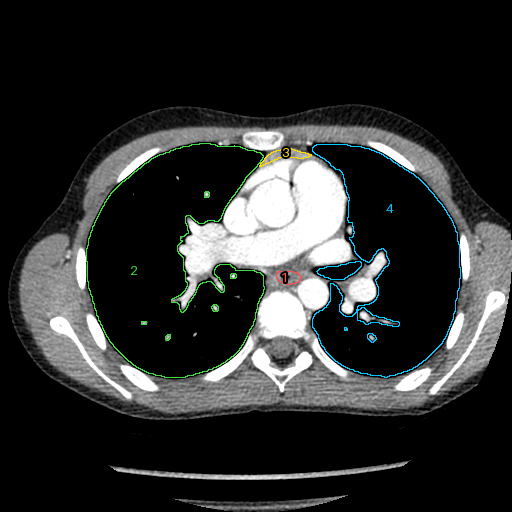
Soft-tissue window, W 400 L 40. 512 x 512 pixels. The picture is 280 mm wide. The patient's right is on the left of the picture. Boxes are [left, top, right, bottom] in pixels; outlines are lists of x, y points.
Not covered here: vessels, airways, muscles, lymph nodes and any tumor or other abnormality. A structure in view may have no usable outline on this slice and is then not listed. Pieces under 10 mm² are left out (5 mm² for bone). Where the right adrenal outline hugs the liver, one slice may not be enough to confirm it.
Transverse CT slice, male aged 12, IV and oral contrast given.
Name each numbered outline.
1: esophagus
2: right lung
3: thymus
4: left lung
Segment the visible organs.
Right lung: outline 199,143 240,146 260,152 263,157 245,178 218,221 198,223 189,215 185,217 188,233 180,237 182,241 177,250 183,257 187,286 171,301 177,302 182,312 198,285 206,281 211,281 222,292 224,286 214,274 219,264 230,264 236,270 260,272 264,289 253,325 233,356 207,371 185,377 164,377 136,367 109,341 96,315 88,288 86,248 104,202 122,181 159,154
Heart: outline 285,160 312,161 327,167 338,178 345,198 341,225 332,243 311,261 290,267 270,265 252,255 242,240 236,221 238,198 246,183 260,170
Thymus: outline 284,148 291,148 311,155 303,158 282,156 259,166 268,154 273,151
Vertebral canal: [269, 337, 293, 357]
Esophagus: [276, 271, 301, 284]
Left lung: outline 316,144 361,146 383,154 418,177 453,222 459,244 460,267 453,319 442,343 412,369 387,377 349,369 325,351 312,327 314,314 330,300 330,283 336,285 342,295 339,310 351,316 358,305 368,304 376,298 378,287 375,279 389,262 382,248 369,262 355,253 349,239 354,232 352,223 347,220 349,198 343,175 312,151 with a hole 362,307 372,315 399,324 366,324 357,319 357,311; [316, 261, 361, 279]
Bone: outline 57,316 61,316 68,321 78,340 95,366 109,379 129,392 130,397 127,398 101,376 86,361 79,348 70,337 65,334 57,332 51,327 50,320; [76, 248, 85, 288]; outline 89,314 95,319 101,329 105,340 105,348 103,349 95,342 91,334 87,323 87,316; outline 155,148 157,148 158,150 154,154 118,181 118,177 121,172 132,161 145,152; outline 123,365 129,366 141,372 156,386 156,389 144,390 138,387 122,371 121,367; outline 250,337 252,341 251,349 233,370 215,381 205,378 209,373 227,363 238,354 244,348; [244, 132, 282, 149]; outline 259,348 262,349 269,358 269,365 272,368 280,371 293,367 295,365 297,357 302,352 307,352 311,356 311,363 289,379 285,380 283,385 284,388 281,391 279,386 264,371 255,365 252,356 254,352; [259, 292, 305, 337]; outline 315,339 317,340 319,347 326,356 345,371 345,375 339,375 331,370 318,357 312,346; outline 370,142 380,143 391,148 403,156 414,168 412,170 409,169 386,153 373,147 369,143; outline 425,368 428,368 430,370 429,375 419,385 409,390 400,390 396,388 396,386 406,376 415,371; outline 491,291 501,292 505,298 504,302 489,314 478,335 478,338 463,361 439,388 434,393 431,393 430,390 433,386 452,369 472,342 485,309 486,298; [447, 313, 463, 348]; [460, 236, 470, 279]
Body surface (skin): outline 339,104 382,108 426,129 446,148 474,189 510,222 510,301 487,364 477,382 464,395 433,413 404,417 258,411 197,419 142,419 118,413 79,395 55,381 33,361 22,345 10,316 8,286 11,271 24,244 59,204 82,162 103,137 137,116 166,107 193,106 251,116 279,116